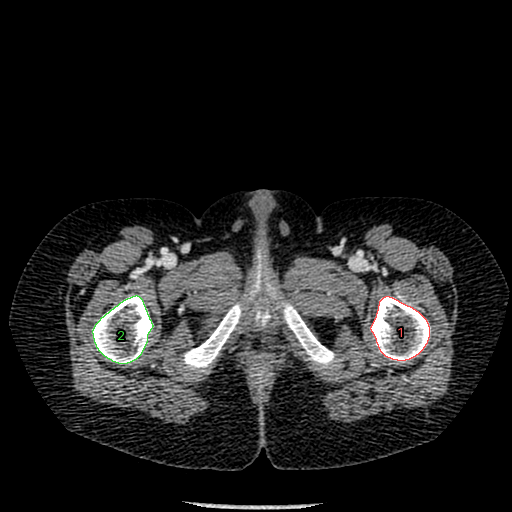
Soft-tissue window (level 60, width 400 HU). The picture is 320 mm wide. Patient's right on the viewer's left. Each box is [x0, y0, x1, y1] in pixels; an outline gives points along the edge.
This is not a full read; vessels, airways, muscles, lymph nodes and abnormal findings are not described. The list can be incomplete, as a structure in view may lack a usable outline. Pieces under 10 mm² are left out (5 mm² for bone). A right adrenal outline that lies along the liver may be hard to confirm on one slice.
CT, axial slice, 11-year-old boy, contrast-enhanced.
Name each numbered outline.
1: left proximal femur
2: right proximal femur
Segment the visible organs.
- Right proximal femur: outline 135,295 142,299 153,326 147,335 147,342 141,354 130,362 118,363 107,358 98,350 92,330 101,317 123,300
- Left proximal femur: outline 385,296 392,297 412,307 428,323 429,337 427,343 418,354 409,359 397,360 385,356 380,351 370,329 376,316 379,301
- Other bones: outline 234,306 238,306 240,310 237,322 214,358 208,364 200,367 196,367 187,363 185,360 186,354 192,349 197,348 204,343 216,330 228,312; outline 287,306 290,306 295,310 305,324 305,326 317,341 331,352 333,357 329,361 323,363 310,358 306,351 298,344 298,340 294,332 284,317 284,310
- Skin surface: outline 263,189 290,192 316,208 364,196 420,198 449,209 482,239 499,265 510,294 483,372 451,420 432,439 406,451 358,465 306,470 280,469 264,459 233,471 171,467 106,447 70,430 34,383 10,324 16,286 41,240 70,212 93,202 157,198 199,212 229,194